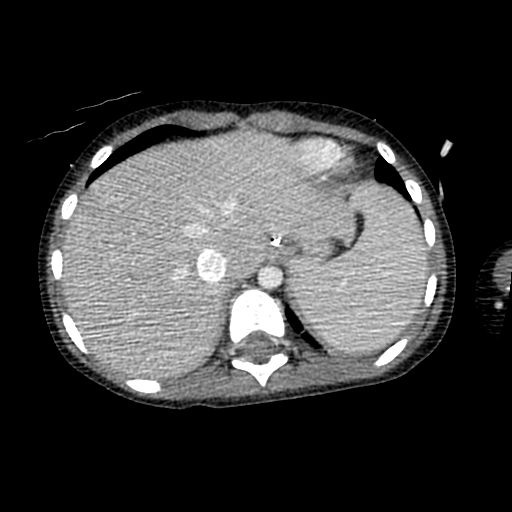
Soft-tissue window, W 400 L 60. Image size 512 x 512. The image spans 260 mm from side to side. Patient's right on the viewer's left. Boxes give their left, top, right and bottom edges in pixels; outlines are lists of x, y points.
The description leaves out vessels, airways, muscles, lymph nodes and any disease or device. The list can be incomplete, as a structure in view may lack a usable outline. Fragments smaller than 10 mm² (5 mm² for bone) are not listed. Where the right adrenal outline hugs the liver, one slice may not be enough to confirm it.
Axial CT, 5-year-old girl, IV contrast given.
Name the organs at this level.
Vertebral canal, right lung, left lung, heart, esophagus, liver and spleen.
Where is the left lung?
At left=288, top=314, right=300, bottom=329; outline (379, 159) (384, 160) (397, 173) (403, 183) (403, 192) (393, 185) (377, 178) (376, 163).
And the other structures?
- Vertebral canal: left=245, top=334, right=271, bottom=360
- Right lung: outline (160, 126) (174, 126) (183, 131) (178, 130) (173, 131) (171, 133) (167, 133) (142, 149) (120, 159) (101, 172) (97, 172) (98, 169) (121, 147) (145, 132)
- Heart: left=297, top=136, right=356, bottom=179
- Esophagus: left=260, top=256, right=270, bottom=266
- Liver: outline (240, 130) (267, 132) (290, 142) (304, 174) (314, 182) (331, 187) (349, 204) (354, 218) (352, 239) (301, 251) (282, 262) (269, 255) (262, 256) (255, 268) (230, 288) (215, 345) (198, 365) (159, 377) (132, 376) (110, 368) (88, 347) (63, 292) (66, 235) (85, 192) (109, 171) (144, 150)
- Spleen: outline (364, 182) (390, 186) (414, 210) (423, 233) (425, 276) (417, 308) (398, 335) (374, 351) (351, 354) (334, 348) (308, 321) (288, 278) (287, 261) (295, 257) (315, 262) (330, 260) (356, 243) (364, 221) (349, 199) (353, 189)
- Bone: left=51, top=250, right=62, bottom=278; left=61, top=194, right=77, bottom=218; left=63, top=315, right=86, bottom=351; left=91, top=146, right=111, bottom=167; left=127, top=379, right=159, bottom=392; left=230, top=289, right=283, bottom=342; outline (277, 354) (282, 354) (287, 359) (282, 365) (275, 369) (267, 377) (263, 385) (251, 373) (244, 369) (235, 367) (232, 363) (232, 361) (235, 359) (244, 362) (247, 361) (254, 365) (260, 366) (268, 363) (271, 357); left=376, top=339, right=406, bottom=365; left=378, top=143, right=394, bottom=162; left=406, top=180, right=422, bottom=202; left=424, top=219, right=435, bottom=245; left=425, top=276, right=436, bottom=305
- Body surface (skin): outline (180, 100) (226, 103) (301, 100) (332, 104) (374, 120) (407, 149) (427, 175) (441, 201) (453, 241) (457, 269) (457, 292) (451, 318) (437, 346) (422, 361) (394, 379) (364, 387) (238, 407) (170, 409) (117, 395) (83, 375) (64, 358) (48, 328) (38, 283) (40, 236) (54, 193) (82, 151) (107, 126) (136, 110); left=474, top=242, right=510, bottom=325